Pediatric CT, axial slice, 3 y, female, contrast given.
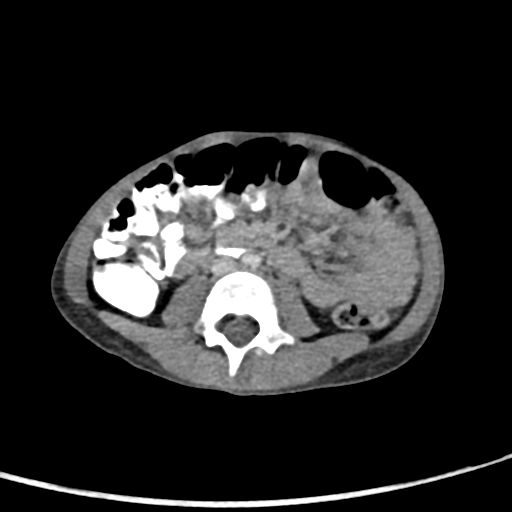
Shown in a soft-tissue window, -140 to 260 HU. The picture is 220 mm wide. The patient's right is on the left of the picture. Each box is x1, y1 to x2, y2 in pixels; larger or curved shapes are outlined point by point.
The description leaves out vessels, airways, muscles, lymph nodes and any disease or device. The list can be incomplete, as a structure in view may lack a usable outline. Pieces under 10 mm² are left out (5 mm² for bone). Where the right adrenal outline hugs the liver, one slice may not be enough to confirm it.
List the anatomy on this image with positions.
- Small intestine: outline [261, 135, 300, 142, 312, 150, 342, 150, 365, 164, 375, 207, 388, 219, 404, 220, 415, 232, 418, 275, 412, 295, 404, 305, 343, 299, 328, 307, 317, 307, 306, 299, 299, 282, 283, 273, 261, 249, 244, 252, 238, 258, 217, 254, 206, 266, 182, 278, 166, 277, 160, 281, 148, 273, 130, 250, 112, 257, 95, 256, 93, 241, 100, 236, 102, 223, 114, 204, 154, 166, 180, 152, 192, 152, 220, 141, 240, 141]
- Large intestine: outline [120, 256, 129, 256, 134, 259, 158, 286, 156, 302, 152, 310, 145, 316, 132, 314, 112, 305, 97, 292, 94, 286, 92, 277, 93, 260, 95, 258, 112, 259]; x1=332 y1=301 x2=400 y2=329; outline [370, 167, 375, 167, 382, 171, 397, 189, 406, 210, 406, 214, 403, 217, 388, 217, 376, 205, 368, 174, 368, 170]
- Bones: outline [236, 272, 251, 274, 266, 284, 276, 310, 277, 325, 292, 337, 293, 342, 280, 343, 272, 353, 258, 346, 249, 348, 243, 354, 235, 373, 231, 375, 228, 355, 221, 345, 206, 344, 203, 333, 205, 326, 200, 320, 211, 291, 221, 279] with a hole [229, 312, 249, 314, 260, 325, 259, 333, 242, 348, 233, 346, 214, 329, 213, 325]
- Skin surface: outline [249, 126, 323, 132, 346, 147, 353, 146, 404, 178, 425, 201, 436, 223, 443, 249, 443, 292, 426, 339, 397, 368, 358, 383, 296, 393, 238, 395, 213, 391, 169, 381, 104, 351, 82, 336, 61, 314, 52, 294, 53, 270, 62, 246, 86, 210, 110, 187, 140, 166, 201, 136, 239, 132]